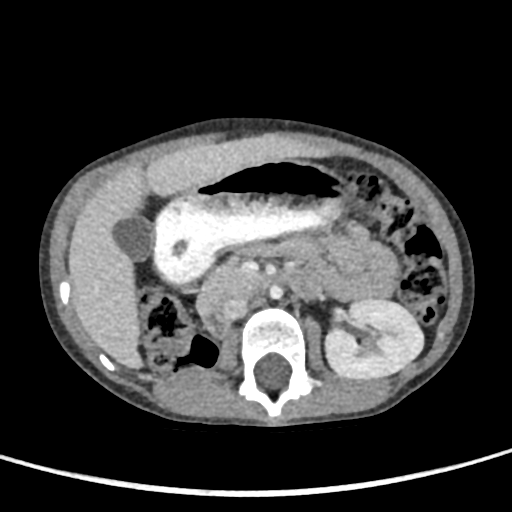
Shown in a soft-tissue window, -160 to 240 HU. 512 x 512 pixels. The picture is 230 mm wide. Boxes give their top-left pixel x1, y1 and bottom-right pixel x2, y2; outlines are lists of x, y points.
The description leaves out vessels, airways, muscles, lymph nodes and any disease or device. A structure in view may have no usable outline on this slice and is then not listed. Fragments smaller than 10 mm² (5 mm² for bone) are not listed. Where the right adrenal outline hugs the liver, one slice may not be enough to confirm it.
Pediatric CT, axial slice, girl, 4 years old, contrast given.
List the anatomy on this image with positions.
Spinal canal: x1=254 y1=353 x2=291 y2=389. Liver at outline [255, 136, 322, 142, 337, 151, 331, 155, 279, 156, 256, 161, 168, 195, 148, 195, 134, 211, 114, 217, 108, 225, 109, 238, 131, 263, 136, 274, 137, 343, 143, 366, 132, 367, 118, 361, 93, 339, 83, 325, 70, 280, 72, 238, 89, 196, 106, 178, 126, 166, 147, 164, 170, 152]. The gallbladder is at x1=111 y1=214 x2=153 y2=261. Stomach: outline [280, 159, 317, 164, 340, 176, 349, 188, 349, 198, 342, 213, 318, 232, 287, 233, 231, 249, 218, 256, 205, 275, 185, 285, 175, 285, 165, 279, 154, 263, 158, 213, 185, 190, 260, 162]. Pancreas: x1=202 y1=263 x2=269 y2=300. Duodenum at outline [200, 292, 208, 301, 212, 303, 220, 303, 222, 305, 222, 314, 228, 324, 228, 328, 225, 335, 221, 339, 217, 339, 212, 335, 202, 321, 195, 302, 196, 297]; x1=271 y1=275 x2=287 y2=284. The small intestine is at outline [343, 220, 359, 222, 395, 253, 397, 285, 391, 296, 362, 297, 345, 302, 323, 295, 313, 300, 301, 299, 289, 289, 290, 259, 247, 258, 234, 252, 275, 238, 318, 234]. Large intestine at outline [146, 285, 167, 290, 182, 301, 191, 320, 217, 343, 221, 359, 216, 368, 206, 372, 166, 375, 148, 367, 140, 335, 138, 306, 138, 294]; outline [354, 169, 367, 170, 387, 180, 418, 209, 441, 243, 448, 297, 441, 317, 429, 327, 422, 324, 398, 297, 401, 264, 397, 250, 354, 205, 351, 184, 343, 175]. Left kidney at outline [368, 299, 389, 300, 403, 306, 419, 326, 424, 339, 423, 346, 411, 362, 389, 375, 358, 379, 344, 377, 330, 366, 324, 339, 330, 331, 339, 329, 357, 341, 364, 342, 367, 335, 351, 321, 350, 311, 353, 304]. Bones: x1=60 y1=282 x2=69 y2=303; x1=100 y1=355 x2=113 y2=369; outline [275, 308, 289, 314, 299, 326, 303, 339, 304, 369, 311, 380, 311, 388, 305, 395, 288, 399, 282, 405, 280, 413, 271, 416, 261, 403, 246, 399, 239, 391, 245, 379, 242, 356, 243, 330, 253, 315] with a hole [269, 351, 280, 353, 292, 367, 289, 387, 274, 404, 256, 388, 252, 372, 255, 362]. The skin surface is at outline [220, 117, 299, 120, 371, 140, 415, 165, 438, 187, 455, 210, 467, 236, 473, 261, 474, 291, 469, 323, 456, 350, 441, 369, 392, 407, 358, 419, 285, 427, 183, 423, 151, 414, 113, 394, 88, 375, 58, 341, 44, 309, 38, 267, 42, 229, 58, 193, 83, 167, 114, 150, 172, 128].